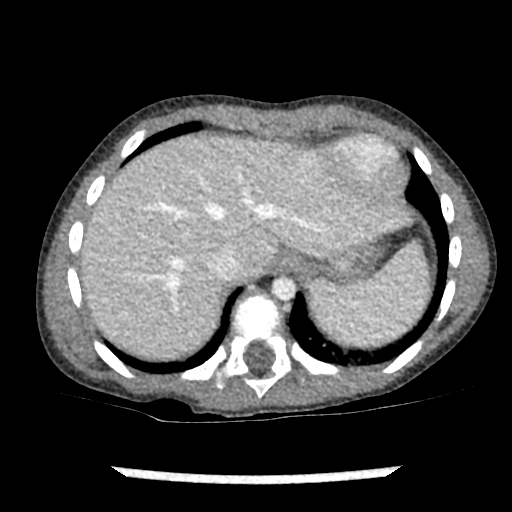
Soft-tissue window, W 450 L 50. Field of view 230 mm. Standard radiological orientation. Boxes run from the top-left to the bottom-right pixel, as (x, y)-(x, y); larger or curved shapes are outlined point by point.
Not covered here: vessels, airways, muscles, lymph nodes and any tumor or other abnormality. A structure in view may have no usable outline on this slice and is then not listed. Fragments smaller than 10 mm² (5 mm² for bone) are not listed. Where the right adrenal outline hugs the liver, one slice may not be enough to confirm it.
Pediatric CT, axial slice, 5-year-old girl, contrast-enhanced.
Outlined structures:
The spinal canal is at (243, 341)-(275, 372). Right lung at (120, 355)-(168, 371); outline (192, 123) (196, 123) (198, 127) (190, 131) (174, 135) (172, 137) (162, 139) (156, 143) (152, 143) (145, 148) (142, 148) (143, 144) (153, 136); outline (219, 332) (221, 332) (222, 337) (213, 352) (198, 365) (192, 366) (189, 363) (189, 360) (194, 356) (197, 356) (204, 350). Left lung at outline (413, 162) (423, 173) (439, 201) (441, 217) (447, 232) (447, 262) (445, 264) (445, 277) (441, 293) (428, 323) (420, 331) (416, 331) (416, 329) (430, 311) (436, 293) (438, 274) (440, 271) (440, 254) (436, 236) (430, 222) (422, 210) (413, 203) (408, 196) (409, 186) (412, 181). The heart is at outline (356, 133) (382, 136) (401, 153) (407, 175) (403, 191) (394, 201) (370, 203) (356, 199) (342, 191) (322, 169) (318, 155) (321, 144) (333, 138). Esophagus: (268, 247)-(300, 276). The liver is at outline (188, 136) (221, 136) (311, 149) (324, 175) (343, 194) (369, 205) (403, 203) (413, 223) (323, 257) (282, 244) (272, 253) (265, 273) (254, 278) (241, 274) (242, 256) (235, 245) (221, 246) (210, 260) (220, 282) (219, 312) (210, 336) (197, 350) (184, 357) (167, 361) (142, 359) (110, 341) (92, 316) (81, 273) (84, 233) (97, 202) (126, 165) (162, 144). Spleen at outline (413, 240) (418, 240) (421, 245) (429, 273) (427, 303) (414, 324) (395, 340) (373, 348) (349, 347) (330, 336) (314, 314) (308, 283) (326, 280) (349, 285) (367, 279). The stomach is at outline (374, 239) (377, 239) (381, 244) (381, 250) (376, 263) (365, 276) (357, 281) (341, 283) (326, 277) (314, 276) (309, 270) (308, 260) (310, 259) (320, 260). The bones are at (67, 268)-(81, 306); (68, 222)-(83, 252); (86, 176)-(104, 204); outline (95, 342) (98, 342) (105, 346) (122, 363) (132, 375) (132, 377) (126, 377) (111, 367) (96, 351) (94, 346); (121, 130)-(144, 157); outline (221, 346) (224, 349) (225, 357) (218, 363) (212, 374) (207, 379) (186, 379) (182, 377) (182, 375) (186, 371) (200, 366) (207, 361) (216, 353); outline (256, 296) (263, 296) (276, 307) (278, 323) (272, 329) (271, 334) (273, 336) (277, 334) (285, 342) (285, 352) (290, 363) (290, 369) (260, 397) (246, 380) (262, 380) (275, 375) (271, 367) (276, 355) (265, 339) (252, 339) (244, 347) (242, 359) (248, 369) (246, 372) (227, 375) (223, 370) (230, 357) (233, 340) (236, 336) (241, 335) (234, 323) (237, 310) (241, 303); outline (294, 343) (297, 344) (305, 353) (312, 358) (335, 367) (337, 371) (334, 374) (311, 373) (300, 361) (292, 355) (291, 351); outline (418, 341) (421, 342) (421, 346) (417, 353) (408, 362) (393, 372) (386, 373) (384, 371) (403, 352); (414, 148)-(431, 173); (438, 280)-(455, 320); (441, 194)-(454, 222); (449, 236)-(462, 267). The skin surface is at outline (202, 94) (269, 102) (323, 95) (358, 96) (391, 106) (425, 131) (467, 179) (484, 210) (494, 241) (496, 269) (493, 286) (485, 306) (466, 334) (432, 365) (391, 392) (297, 414) (220, 417) (198, 413) (171, 401) (129, 401) (85, 387) (60, 370) (43, 344) (36, 313) (40, 251) (58, 200) (86, 158) (126, 118) (162, 100).